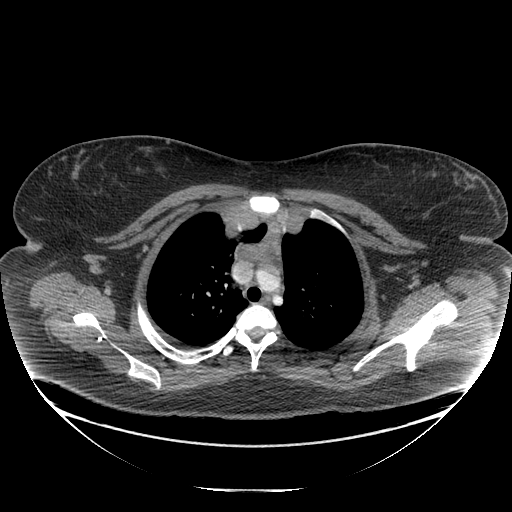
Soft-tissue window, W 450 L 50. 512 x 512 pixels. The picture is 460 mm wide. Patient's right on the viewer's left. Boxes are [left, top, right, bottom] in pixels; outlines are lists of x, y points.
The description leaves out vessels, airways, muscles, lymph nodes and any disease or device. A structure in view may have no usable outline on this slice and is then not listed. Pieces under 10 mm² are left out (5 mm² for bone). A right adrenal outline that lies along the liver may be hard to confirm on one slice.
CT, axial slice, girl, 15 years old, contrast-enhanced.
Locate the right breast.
Outline 126,135 150,135 184,142 234,160 244,170 235,177 173,191 110,231 65,239 32,239 20,233 13,216 13,204 22,183 38,164 78,142.
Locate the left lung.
Outline 307,220 319,220 335,228 347,240 362,288 362,312 355,327 345,337 322,349 291,341 275,313 275,309 285,302 283,237 287,234 297,236.
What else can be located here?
Spinal canal: outline 256,326 263,328 265,331 264,335 259,340 253,339 248,333 249,329
Right lung: outline 208,212 219,216 224,236 235,242 229,270 224,274 230,278 229,286 239,291 247,305 236,314 231,327 222,336 195,345 171,335 153,319 147,302 147,288 153,266 167,240 187,220; outline 263,224 265,226 265,233 258,241 251,241 244,238 246,232 249,230 253,230
Left breast: outline 359,142 431,150 472,165 502,193 508,213 506,230 495,240 483,241 413,227 383,215 349,193 310,180 293,161 313,152
Bones: outline 83,311 91,313 96,318 100,328 106,336 105,337 94,326 78,326 74,324 75,322 73,316; outline 112,344 114,344 121,350 142,363 155,369 160,377 160,386 157,387 154,382 148,379 130,375 128,372 131,367 129,359; outline 139,305 154,330 166,343 177,350 191,351 210,347 234,328 239,317 253,305 261,305 266,308 273,316 276,324 273,328 265,329 258,325 244,332 254,344 259,343 268,332 273,332 277,338 262,351 255,370 251,365 251,353 235,337 217,354 195,363 183,363 166,356 149,341 138,321; [224, 347, 231, 355]; outline 257,196 267,196 275,198 278,202 278,208 274,212 270,213 254,210 250,205 250,200 253,197; [311, 210, 319, 215]; outline 331,218 339,224 341,229 330,220; outline 443,300 451,302 456,307 458,315 453,320 453,325 443,324 434,329 428,342 416,353 414,360 415,367 412,370 409,370 406,366 406,348 404,344 400,342 389,345 366,361 357,370 354,369 367,354 389,341 394,336 401,334 405,328 411,327 432,307
Skin surface: outline 130,135 171,138 239,160 286,160 363,142 397,144 447,154 484,173 498,187 506,205 507,230 500,242 511,252 511,288 494,350 478,378 435,421 421,421 420,424 378,435 309,446 226,448 189,445 113,431 64,416 32,379 19,353 2,296 0,256 22,241 13,217 13,205 22,183 41,162 85,139